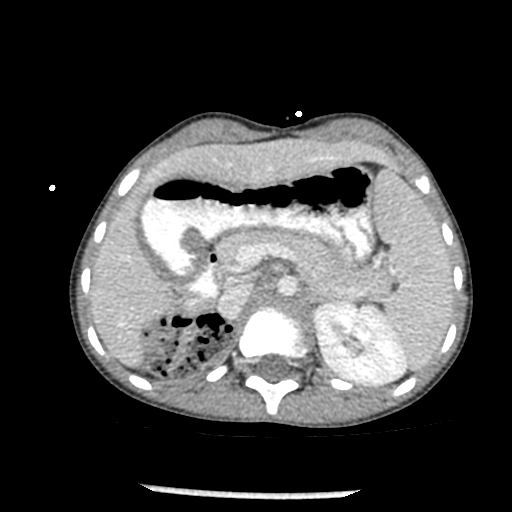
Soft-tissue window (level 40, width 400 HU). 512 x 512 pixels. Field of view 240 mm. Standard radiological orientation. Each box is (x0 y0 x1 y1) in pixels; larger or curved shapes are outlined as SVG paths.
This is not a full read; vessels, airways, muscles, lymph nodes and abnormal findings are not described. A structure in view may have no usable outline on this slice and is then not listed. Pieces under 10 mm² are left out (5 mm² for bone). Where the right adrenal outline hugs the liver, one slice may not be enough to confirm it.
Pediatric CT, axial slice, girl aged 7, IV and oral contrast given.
Anatomy:
The liver is at outline M277 139L365 142L383 151L394 164L353 160L264 182H238L191 172L169 173L154 180L137 203L135 230L149 262L184 304L166 308L141 324L139 342L144 366L133 367L118 360L105 345L96 326L91 283L98 254L126 195L156 160L171 152L202 145Z. The stomach is at outline M350 164L360 165L374 176L371 201L374 243L360 265H349L327 241L308 231L262 226L218 238L207 248L193 274L175 276L160 267L138 235L140 205L148 190L167 176L195 177L227 185H253L282 182Z. Large intestine: outline M207 311H215L236 325L223 348L199 372L190 377L168 381L155 376L147 367L148 358L142 346L143 327L166 312Z. Duodenum: outline M212 250L217 251L221 258V265L217 273L219 287L218 295L213 304L209 307L200 309L190 307L186 305V300L189 294L180 288L178 284L181 281L182 282L195 277L202 268L209 252Z. The pancreas is at outline M254 230L289 231L314 238L324 244L348 268L369 267L385 270L390 276V290L378 297H328L317 291L303 276L298 267L297 254L289 246L278 241H246L236 248L232 259L225 262L217 247L219 241Z. Spinal canal at outline M266 353L280 354L286 357L290 362L289 369L274 381H269L265 378L260 372L257 365V359L261 355Z. Left adrenal gland: (307 289 325 306). Left kidney at outline M332 301L373 306L389 320L397 331L405 357V371L401 376L383 384L361 385L342 378L326 364L313 318L318 306Z. The spleen is at outline M382 169L398 175L429 207L441 230L451 269L452 297L445 332L428 361L414 370L408 364L398 328L384 312L396 285V268L374 217L377 177Z. The bones are at (81 268 90 292); (87 327 104 354); (94 222 105 242); (118 170 138 195); (129 375 151 389); (207 366 226 381); outline M267 308H272L295 323L293 326L297 329L299 336L295 343L300 348L305 349L302 355L293 357L277 352H270L246 357L243 354L239 344L246 324L252 315Z; outline M253 375L260 377L270 384H276L282 380L291 379L298 386L288 391L282 396L277 405L275 413L272 414L268 412L266 407V401L263 396L256 389L246 385L247 379Z; (331 379 351 390); (393 378 415 395); (415 176 429 193); (441 325 455 352); (442 223 452 244); (453 266 462 289). Skin surface at outline M207 112H225L276 125L330 113L365 114L398 133L427 165L465 243L471 271L472 307L467 335L458 355L440 380L419 399L385 417L352 427L306 429L263 423L216 422L179 415L139 401L114 386L91 363L76 335L69 299L70 273L82 236L107 190L138 152L179 122Z.